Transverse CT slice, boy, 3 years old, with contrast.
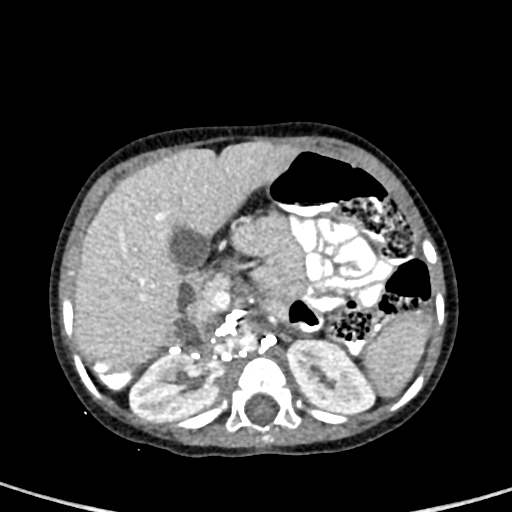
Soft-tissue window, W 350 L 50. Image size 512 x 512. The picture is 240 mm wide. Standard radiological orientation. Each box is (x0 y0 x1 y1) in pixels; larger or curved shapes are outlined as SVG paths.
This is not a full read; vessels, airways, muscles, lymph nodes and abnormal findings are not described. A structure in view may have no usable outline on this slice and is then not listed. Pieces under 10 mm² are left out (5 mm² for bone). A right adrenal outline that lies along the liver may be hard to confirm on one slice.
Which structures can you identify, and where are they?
[{"structure": "spinal canal", "location": ["(246 393 277 424)"]},
{"structure": "liver", "location": ["outline M243 143L287 145L295 148V152L211 236L190 224H181L170 230L165 252L175 272L176 283L165 344L151 355L125 366L106 363L84 349L76 340L74 329L78 270L88 228L111 191L137 170L183 150L205 148L218 156L225 148Z"]},
{"structure": "gallbladder", "location": ["(167 226 209 268)"]},
{"structure": "spleen", "location": ["outline M403 320L423 322L428 328V335L421 355L405 385L395 396L386 397L377 393L364 367L363 356L366 349L384 328Z"]},
{"structure": "pancreas", "location": ["outline M219 273L229 275L232 279L231 284L229 287L218 289L212 294L210 303L213 310L206 320L199 322L197 320V309L202 293L208 283Z"]},
{"structure": "duodenum", "location": ["(169 271 208 351)", "(259 298 285 318)"]},
{"structure": "small intestine", "location": ["outline M274 209L300 218L313 219L324 215L353 223L377 256L392 266L376 302L366 307L355 297H349L325 314L318 331L305 333L289 326L285 321L286 303L262 295L246 275L263 260L243 255L231 245V236L238 227Z"]},
{"structure": "large intestine", "location": ["outline M83 353L89 354L105 365L117 368H126L130 366L137 367V375L130 385L121 390L114 391L102 384L94 376L82 355Z", "outline M302 149H313L349 160L380 180L407 214L416 235L417 253L430 269L433 292L431 321L428 323L420 318L390 321L381 327L355 359L339 342L324 335L326 317L349 299L358 301L365 308H372L395 268L378 255L354 222L326 213L313 217L295 215L269 199L266 194L269 183Z"]},
{"structure": "right kidney", "location": ["outline M184 353L190 356L192 364L177 374L176 383L185 385L192 391L206 385H216L219 390L213 402L198 413L166 423H153L135 414L129 404L131 387L148 367L162 356Z"]},
{"structure": "left kidney", "location": ["outline M300 339L324 340L340 346L371 386L375 397L373 404L353 414L327 411L313 404L300 388L287 360L289 346Z"]},
{"structure": "skeleton", "location": ["(63 301 72 334)", "outline M75 356L79 358L87 376L99 396L93 393L82 380L76 367Z", "outline M224 401L226 402L225 407H223L209 422L204 425L196 428H189L179 425L181 422L187 419L195 417L210 410L220 408Z", "outline M256 358L271 360L283 374L285 383L282 387L289 391L291 407L300 419L295 427L274 423L280 410V405L272 395L263 391L253 393L244 403L243 412L250 425L240 426L232 431L226 427L232 414V394L241 389L238 382L244 368Z", "(311 410 345 423)", "outline M420 377L422 378V383L416 393L400 406L395 409H392V407L403 397L415 381Z", "(423 241 436 262)", "(436 294 443 323)"]},
{"structure": "outer skin contour", "location": ["outline M288 121L330 124L373 144L408 178L436 220L451 256L458 299L456 334L439 380L426 401L405 422L368 443L340 452L185 457L121 437L101 424L82 404L62 370L52 340L50 271L56 243L72 203L88 177L107 157L144 136L185 127Z"]}]